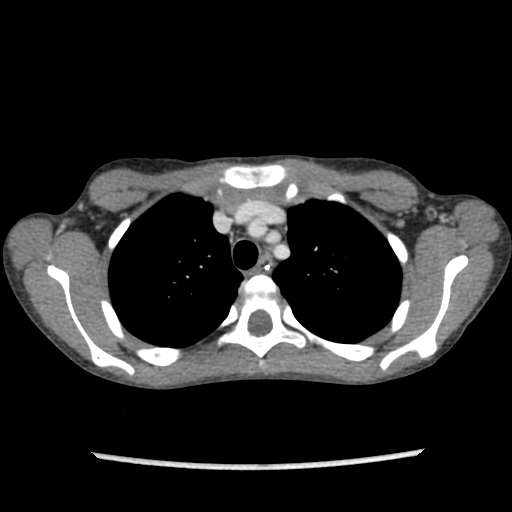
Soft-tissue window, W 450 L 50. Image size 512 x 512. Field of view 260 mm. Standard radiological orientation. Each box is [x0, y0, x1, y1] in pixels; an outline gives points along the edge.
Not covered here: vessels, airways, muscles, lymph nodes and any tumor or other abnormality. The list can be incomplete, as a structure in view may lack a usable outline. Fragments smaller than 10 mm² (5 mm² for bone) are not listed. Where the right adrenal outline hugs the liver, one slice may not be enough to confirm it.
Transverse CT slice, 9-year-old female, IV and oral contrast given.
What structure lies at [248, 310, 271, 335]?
Spinal canal.
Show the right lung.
Outline 175,193 201,198 209,203 213,208 211,223 227,238 231,249 243,240 251,242 257,249 255,262 239,271 242,279 226,316 207,335 184,347 156,345 131,333 114,309 108,284 112,254 127,230 160,200.
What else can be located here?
Esophagus: [257, 253, 273, 273]
Left lung: outline 313,198 338,202 361,214 384,236 401,267 400,297 390,320 375,333 355,343 331,341 308,330 294,316 272,278 276,266 290,255 287,210
Skeleton: outline 50,265 63,270 68,275 70,301 77,320 88,337 100,349 130,365 134,370 132,374 130,374 123,368 115,365 100,366 94,362 91,356 90,348 71,316 66,301 66,295 62,285 47,272 47,268; [101, 301, 122, 337]; [109, 219, 129, 247]; [138, 348, 178, 365]; outline 259,275 268,277 274,284 275,290 267,295 270,299 275,300 280,310 281,324 288,331 299,334 304,338 305,343 303,346 298,347 293,343 280,341 263,355 259,356 251,349 239,343 220,341 224,335 231,333 235,329 245,301 252,295 245,291 245,283 254,276 with a hole 258,308 263,308 270,314 273,324 272,330 262,337 251,336 246,328 249,314; [221, 165, 284, 188]; [222, 306, 237, 325]; outline 287,306 291,310 291,313 294,318 309,333 315,337 337,344 367,346 372,349 371,354 361,360 351,360 338,355 320,342 318,342 317,340 311,340 303,331 287,323 284,320 283,313; [286, 184, 297, 198]; [329, 193, 343, 201]; outline 461,255 464,255 468,261 452,280 448,306 435,333 436,349 434,352 425,357 421,357 415,349 408,350 392,360 387,367 383,369 380,363 390,352 419,337 434,322 441,305 445,267 452,259; [388, 234, 407, 261]; [392, 301, 409, 331]
Outer skin contour: outline 279,154 362,157 388,162 437,192 480,198 510,225 510,269 462,335 439,359 415,373 364,385 273,379 227,381 173,389 124,385 88,372 61,352 28,317 1,271 1,240 9,230 28,215 66,208 89,178 109,162 124,158 201,160